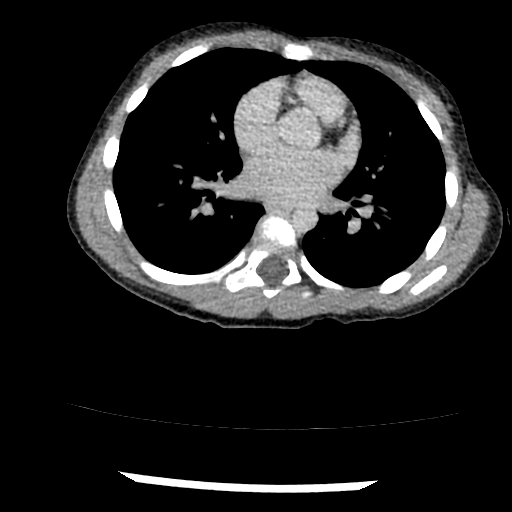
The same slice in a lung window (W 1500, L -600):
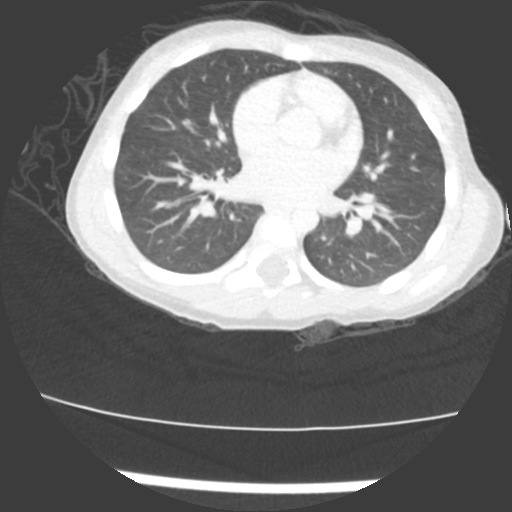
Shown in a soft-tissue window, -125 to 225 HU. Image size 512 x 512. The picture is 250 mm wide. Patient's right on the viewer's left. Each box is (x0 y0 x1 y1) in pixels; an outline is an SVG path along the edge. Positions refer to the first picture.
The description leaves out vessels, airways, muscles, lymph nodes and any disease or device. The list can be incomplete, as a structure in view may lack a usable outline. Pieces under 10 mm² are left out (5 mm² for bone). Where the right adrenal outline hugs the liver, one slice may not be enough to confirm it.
CT, axial slice, male aged 4, contrast-enhanced.
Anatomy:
Right lung: outline M221 48L249 52V86L237 100L231 120L241 168L226 179L222 169H218L213 178L193 173L189 187L203 193L199 202L189 210L187 222L199 214L214 216L215 199L245 202L249 205V238L218 267L202 273H179L153 263L130 238L114 190V167L126 121L148 91L169 70Z; about 51.5 cm² on this slice
Heart: outline M298 72H308L337 87L353 106L360 129V146L351 168L324 198L306 206L266 201L252 191L235 132L236 111L247 93L266 82Z; about 31.5 cm² on this slice
Spinal canal: (257 256 288 283)
Left lung: outline M265 52L296 62H352L375 70L409 97L436 138L445 165L443 213L421 252L407 266L382 281L363 287L345 285L323 275L308 260L302 241L316 227L321 216L339 214L346 217L345 232L349 236L356 234L362 228V222L370 220L376 209L388 220L392 218L389 210L376 202L371 193L352 195L348 199L334 194L356 166L362 149V123L352 100L333 81L305 67L263 78L262 55Z with a hole M382 163L384 168L373 180L369 172Z; about 45.0 cm² on this slice
Esophagus: (263 203 287 215)
Skeleton: (103 136 118 167); (104 190 121 230); (126 84 147 111); outline M242 252L244 253V260L240 265L224 273L218 280H210L202 283L186 285L165 283L154 279L141 266V264L145 262L163 270L177 274L205 275L218 272L231 263Z; (172 46 206 65); outline M254 250L267 252V255L259 262L255 268V272L261 278L263 284L261 286H246L235 291L229 290L226 286L227 277L245 267L248 263V258Z; (263 216 294 245); (263 289 278 297); (283 260 300 285); (285 44 311 59); outline M302 256L316 272L341 288L336 289L332 287H327L315 282L302 267Z; (380 272 410 293); (410 265 446 294); (418 102 442 139); (426 226 445 259); (445 172 458 206)
Outer skin contour: outline M233 21L261 24L299 35L346 37L378 44L412 60L443 84L459 110L473 159L499 200L503 220L493 253L465 283L427 309L405 317L359 322L321 321L296 328H234L191 319L142 299L116 283L87 255L70 227L68 193L80 159L108 103L137 61L159 42L202 24Z